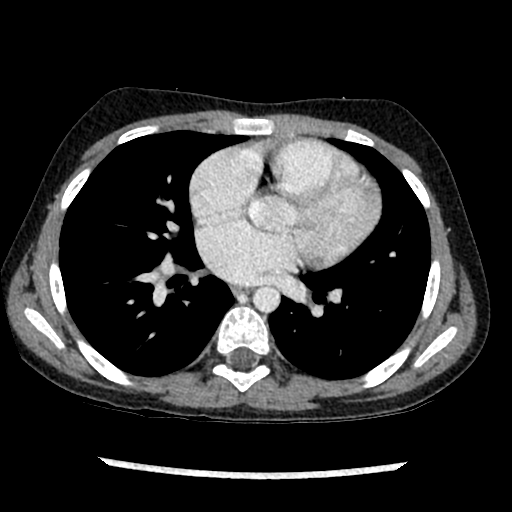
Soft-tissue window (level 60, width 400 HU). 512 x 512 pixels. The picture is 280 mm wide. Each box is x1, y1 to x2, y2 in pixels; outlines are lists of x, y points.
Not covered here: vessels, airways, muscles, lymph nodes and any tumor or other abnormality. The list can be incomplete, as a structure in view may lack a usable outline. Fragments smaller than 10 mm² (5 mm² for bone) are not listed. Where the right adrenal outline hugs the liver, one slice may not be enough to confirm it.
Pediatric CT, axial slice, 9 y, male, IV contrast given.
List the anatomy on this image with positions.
- Spinal canal: x1=229 y1=346 x2=256 y2=368
- Right lung: outline [181, 130, 242, 138, 206, 155, 193, 168, 187, 182, 193, 245, 201, 265, 191, 269, 179, 263, 168, 247, 156, 265, 148, 271, 125, 277, 123, 282, 150, 284, 154, 308, 161, 308, 166, 299, 176, 293, 169, 285, 170, 279, 176, 275, 186, 277, 179, 286, 179, 301, 186, 307, 192, 301, 184, 296, 184, 287, 195, 288, 207, 276, 220, 280, 229, 289, 233, 300, 201, 350, 188, 363, 160, 375, 140, 375, 115, 365, 105, 357, 74, 320, 68, 308, 60, 268, 60, 235, 70, 205, 90, 175, 115, 148, 143, 136] with a hole [156, 190, 166, 198, 174, 199, 175, 216, 155, 202] with a hole [169, 218, 182, 227, 179, 240, 161, 238, 154, 241, 144, 232, 139, 233, 141, 229, 165, 231, 163, 222] with a hole [144, 308, 148, 311, 134, 321, 133, 317] with a hole [155, 329, 158, 331, 155, 336, 136, 352, 129, 352]; 79.8 cm²
- Left lung: outline [336, 141, 368, 146, 380, 154, 403, 177, 419, 201, 429, 233, 429, 268, 423, 298, 408, 333, 376, 365, 358, 375, 340, 379, 315, 375, 293, 363, 278, 346, 270, 328, 270, 317, 283, 298, 300, 304, 312, 318, 322, 317, 324, 309, 331, 304, 341, 305, 344, 289, 340, 285, 327, 289, 325, 301, 319, 303, 314, 298, 314, 291, 319, 288, 309, 287, 303, 278, 309, 274, 325, 274, 345, 264, 374, 233, 382, 219, 384, 195, 378, 178, 363, 161, 337, 145]; 52.1 cm²
- Heart: outline [284, 136, 324, 141, 363, 166, 380, 191, 379, 218, 362, 241, 328, 267, 296, 271, 261, 285, 230, 283, 211, 272, 198, 253, 190, 179, 202, 161, 215, 152, 249, 140]; 67.4 cm²
- Esophagus: x1=230 y1=285 x2=252 y2=294
- Bones: outline [27, 308, 36, 311, 43, 317, 60, 339, 63, 344, 63, 347, 59, 348, 49, 337, 40, 331, 28, 319, 25, 313, 25, 310]; x1=49 y1=264 x2=65 y2=312; outline [86, 169, 89, 172, 85, 181, 69, 204, 65, 208, 62, 208, 61, 201, 66, 188, 77, 175]; outline [79, 341, 91, 347, 117, 368, 125, 376, 129, 383, 118, 383, 102, 375, 86, 359, 81, 352, 78, 345]; x1=118 y1=126 x2=156 y2=143; outline [219, 365, 224, 365, 234, 372, 249, 373, 259, 366, 265, 366, 269, 371, 263, 377, 255, 381, 247, 389, 241, 391, 227, 378, 213, 371, 213, 369]; x1=218 y1=307 x2=268 y2=353; x1=234 y1=118 x2=272 y2=134; x1=345 y1=130 x2=373 y2=145; outline [405, 349, 409, 350, 405, 359, 391, 375, 376, 385, 365, 387, 367, 382, 365, 377, 370, 371, 390, 357]; outline [404, 170, 410, 171, 420, 181, 429, 198, 428, 206, 425, 206, 422, 203, 408, 183, 403, 173]; outline [451, 327, 455, 328, 456, 331, 447, 344, 431, 355, 421, 365, 415, 366, 414, 364, 417, 359, 431, 343, 439, 335]; outline [435, 261, 439, 264, 440, 281, 433, 307, 429, 314, 425, 317, 422, 308, 424, 295, 426, 291, 430, 269]
- Skin surface: outline [126, 87, 178, 90, 248, 102, 312, 98, 380, 99, 405, 108, 432, 136, 447, 161, 483, 267, 490, 305, 489, 326, 483, 346, 472, 363, 448, 386, 413, 409, 365, 419, 309, 423, 232, 423, 151, 411, 126, 411, 70, 393, 40, 375, 26, 362, 14, 338, 1, 298, 1, 260, 66, 134, 100, 98]